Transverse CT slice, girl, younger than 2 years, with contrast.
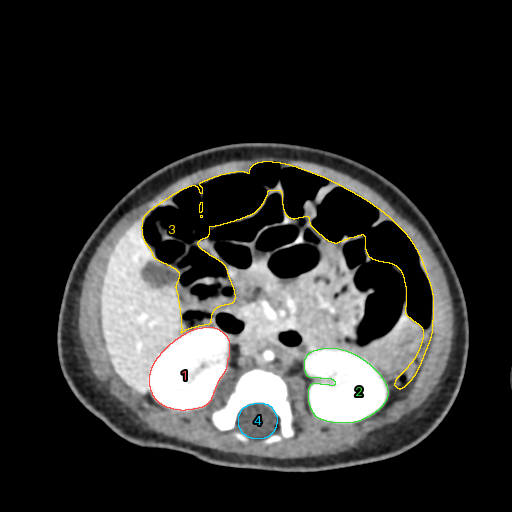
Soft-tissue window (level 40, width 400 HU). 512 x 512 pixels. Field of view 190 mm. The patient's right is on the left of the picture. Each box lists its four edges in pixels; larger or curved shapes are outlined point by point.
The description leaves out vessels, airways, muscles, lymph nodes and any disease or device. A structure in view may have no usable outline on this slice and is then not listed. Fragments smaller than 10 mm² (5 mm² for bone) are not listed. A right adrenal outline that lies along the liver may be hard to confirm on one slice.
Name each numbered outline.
1: right kidney
2: left kidney
3: large intestine
4: spinal canal
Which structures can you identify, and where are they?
- Liver: outline (139, 218) (140, 236) (150, 256) (139, 264) (137, 275) (150, 291) (174, 288) (179, 315) (179, 332) (149, 365) (145, 394) (132, 389) (114, 371) (104, 341) (100, 313) (102, 283) (112, 250); 11.0 cm²
- Gallbladder: left=139, top=260, right=177, bottom=289; 1.2 cm²
- Large intestine: outline (262, 161) (296, 166) (354, 192) (388, 215) (414, 244) (432, 289) (433, 325) (421, 363) (404, 387) (399, 389) (394, 383) (415, 357) (423, 330) (405, 313) (406, 287) (401, 271) (391, 263) (369, 257) (362, 234) (334, 243) (319, 234) (307, 216) (288, 217) (279, 190) (269, 190) (254, 213) (210, 226) (208, 236) (197, 243) (225, 265) (235, 298) (232, 303) (217, 307) (209, 324) (180, 332) (181, 316) (175, 287) (179, 273) (153, 257) (142, 236) (142, 219) (150, 209) (183, 188) (195, 185) (201, 193) (200, 182) (229, 172) (248, 173) (253, 164); 27.1 cm²
- Right kidney: outline (202, 327) (217, 328) (227, 336) (229, 357) (226, 369) (206, 405) (185, 410) (166, 407) (154, 398) (150, 390) (151, 367) (160, 353) (175, 339) (190, 330); 6.9 cm²
- Small intestine: outline (271, 191) (280, 193) (281, 208) (288, 219) (307, 218) (314, 232) (330, 244) (363, 236) (363, 248) (369, 259) (390, 264) (399, 271) (404, 290) (403, 314) (421, 329) (421, 336) (412, 358) (390, 383) (375, 365) (350, 349) (339, 346) (312, 349) (312, 334) (292, 313) (265, 300) (239, 301) (226, 263) (199, 244) (210, 236) (211, 228) (255, 214); 26.5 cm²
- Duodenum: outline (221, 307) (235, 308) (244, 318) (255, 323) (289, 321) (298, 324) (310, 334) (311, 345) (302, 359) (297, 360) (278, 348) (246, 342) (233, 342) (223, 330) (212, 322) (214, 313); 3.7 cm²
- Spinal canal: left=238, top=403, right=277, bottom=438
- Pancreas: left=240, top=303, right=266, bottom=321
- Left kidney: outline (321, 348) (346, 350) (369, 363) (387, 386) (388, 395) (383, 405) (371, 415) (354, 422) (331, 422) (316, 417) (308, 402) (310, 384) (335, 383) (330, 378) (309, 377) (305, 373) (306, 355); 6.6 cm²
- Bones: outline (252, 370) (270, 372) (278, 376) (285, 384) (285, 399) (291, 414) (290, 427) (292, 434) (290, 436) (285, 437) (282, 434) (280, 416) (269, 404) (262, 401) (251, 402) (243, 406) (237, 412) (234, 425) (230, 429) (222, 430) (214, 423) (214, 413) (227, 405) (231, 395) (236, 390) (240, 378)
- Skin surface: outline (228, 144) (303, 146) (358, 162) (396, 186) (433, 229) (463, 292) (469, 338) (463, 377) (449, 410) (439, 424) (413, 447) (380, 461) (325, 471) (263, 471) (226, 467) (174, 451) (137, 445) (103, 424) (71, 390) (58, 357) (58, 316) (68, 276) (82, 247) (112, 207) (139, 182) (185, 156)